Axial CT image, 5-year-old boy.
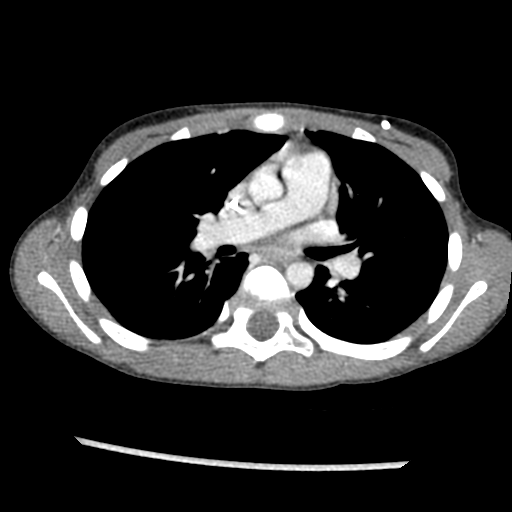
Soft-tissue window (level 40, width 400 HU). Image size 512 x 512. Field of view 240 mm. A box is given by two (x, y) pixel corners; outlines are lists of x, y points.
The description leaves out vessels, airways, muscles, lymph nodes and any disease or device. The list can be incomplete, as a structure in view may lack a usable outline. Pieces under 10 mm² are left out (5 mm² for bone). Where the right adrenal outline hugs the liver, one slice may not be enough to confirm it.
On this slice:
The spinal canal is at (247, 310)-(277, 340). The right lung is at outline (232, 128) (273, 134) (275, 150) (229, 192) (216, 214) (201, 220) (193, 245) (205, 252) (231, 244) (246, 252) (248, 265) (239, 287) (223, 305) (216, 321) (197, 335) (180, 340) (158, 340) (139, 335) (122, 326) (105, 310) (93, 294) (84, 273) (80, 242) (90, 204) (102, 187) (152, 146). Left lung: outline (317, 131) (371, 142) (390, 151) (419, 176) (445, 220) (447, 257) (435, 296) (416, 319) (382, 341) (357, 343) (334, 337) (309, 319) (296, 298) (297, 293) (312, 282) (316, 268) (323, 266) (329, 274) (326, 286) (342, 300) (346, 294) (342, 283) (358, 276) (367, 257) (361, 256) (356, 247) (326, 259) (316, 259) (308, 252) (313, 248) (342, 247) (355, 241) (341, 230) (337, 218) (341, 182) (332, 160) (308, 136) (309, 132). Heart at outline (292, 139) (316, 145) (329, 159) (336, 180) (335, 212) (326, 230) (311, 239) (289, 245) (260, 242) (247, 235) (236, 223) (228, 207) (228, 195) (238, 182). Esophagus at (264, 248)-(283, 262). Bones at outline (43, 271) (52, 277) (61, 290) (73, 312) (99, 338) (98, 342) (93, 342) (82, 331) (57, 294) (53, 290) (41, 284) (38, 281) (37, 277); (70, 207)-(86, 240); outline (72, 261) (76, 262) (79, 265) (89, 286) (89, 294) (87, 300) (83, 299) (79, 295) (73, 283) (70, 273) (70, 263); outline (101, 319) (109, 320) (145, 339) (147, 341) (146, 348) (143, 350) (135, 350) (121, 345) (103, 329) (100, 324); (101, 159)-(126, 184); (172, 128)-(189, 139); outline (239, 307) (248, 308) (252, 311) (246, 322) (246, 331) (257, 341) (270, 339) (279, 328) (277, 313) (286, 312) (292, 319) (293, 328) (311, 343) (312, 352) (308, 356) (293, 350) (280, 350) (264, 360) (256, 360) (239, 348) (232, 346) (217, 347) (212, 338) (218, 334) (225, 333) (232, 326) (234, 312); (219, 303)-(229, 321); (243, 266)-(287, 301); (254, 113)-(283, 130); outline (300, 309) (303, 311) (307, 319) (321, 332) (332, 338) (352, 344) (379, 344) (403, 337) (408, 337) (410, 340) (400, 352) (384, 359) (366, 360) (339, 354) (323, 349) (316, 340) (302, 329) (298, 320); (353, 128)-(374, 140); outline (477, 281) (484, 281) (486, 283) (487, 286) (485, 291) (469, 302) (462, 309) (447, 331) (430, 348) (423, 351) (420, 347) (439, 332) (449, 321) (470, 288); (421, 172)-(444, 200); outline (447, 285) (452, 286) (452, 293) (447, 305) (442, 313) (434, 321) (428, 322) (429, 311) (434, 300) (441, 290); (448, 233)-(462, 270). The skin surface is at outline (234, 102) (293, 102) (383, 114) (414, 122) (437, 135) (453, 155) (461, 190) (468, 204) (482, 217) (510, 230) (510, 303) (493, 329) (467, 349) (402, 375) (312, 391) (214, 388) (149, 381) (113, 369) (43, 330) (20, 305) (10, 281) (12, 253) (26, 228) (71, 188) (97, 146) (120, 125) (166, 108).